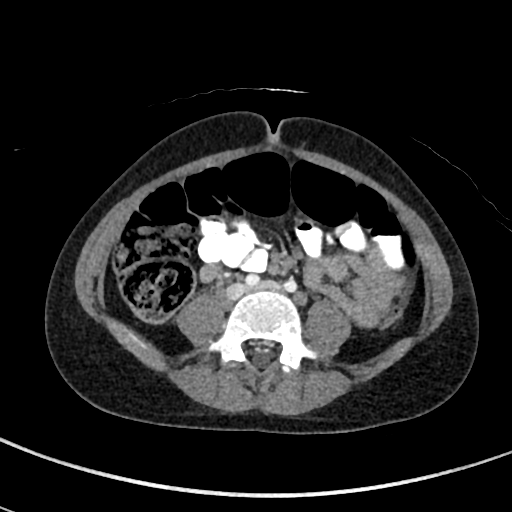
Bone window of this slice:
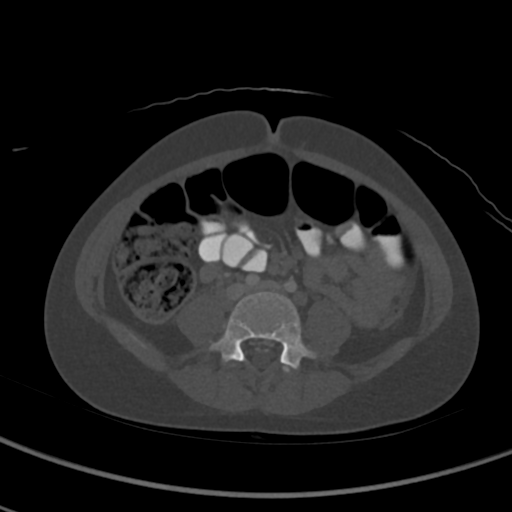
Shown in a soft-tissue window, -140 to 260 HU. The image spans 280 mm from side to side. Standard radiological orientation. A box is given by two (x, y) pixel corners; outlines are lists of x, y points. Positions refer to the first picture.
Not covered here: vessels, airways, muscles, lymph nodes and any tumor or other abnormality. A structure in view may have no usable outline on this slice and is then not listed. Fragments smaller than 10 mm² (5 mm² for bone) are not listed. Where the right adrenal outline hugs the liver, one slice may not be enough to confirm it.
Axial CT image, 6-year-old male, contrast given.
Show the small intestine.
Outline (211, 166) (219, 168) (225, 195) (245, 213) (259, 239) (273, 244) (267, 253) (266, 268) (262, 272) (245, 271) (218, 260) (206, 262) (198, 254) (203, 233) (201, 219) (188, 208) (189, 197) (183, 180) (188, 174); outline (360, 182) (367, 182) (378, 189) (401, 221) (403, 230) (399, 236) (399, 248) (407, 270) (390, 309) (370, 328) (357, 327) (332, 300) (304, 284) (302, 267) (306, 252) (294, 230) (294, 219) (298, 215) (330, 228) (347, 223) (358, 211) (356, 187).
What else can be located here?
- Large intestine: outline (170, 179) (181, 183) (187, 197) (187, 209) (200, 223) (200, 238) (189, 258) (196, 275) (196, 285) (188, 299) (171, 316) (154, 324) (137, 317) (126, 303) (112, 268) (111, 249) (120, 229) (139, 202); outline (262, 151) (280, 154) (287, 160) (290, 171) (296, 162) (303, 160) (351, 178) (355, 183) (353, 215) (337, 226) (327, 225) (300, 210) (290, 191) (287, 211) (279, 217) (260, 217) (243, 209) (226, 193) (221, 167) (230, 160); outline (404, 232) (408, 233) (418, 254) (418, 267) (415, 277) (414, 288) (407, 308) (403, 315) (390, 327) (384, 330) (379, 330) (377, 326) (391, 311) (408, 279) (408, 266) (401, 246) (401, 237)
- Bones: outline (255, 292) (277, 293) (291, 302) (299, 319) (301, 342) (314, 354) (314, 357) (302, 356) (296, 368) (289, 366) (289, 370) (285, 371) (279, 359) (283, 346) (274, 339) (249, 337) (243, 340) (240, 344) (245, 358) (243, 361) (233, 359) (224, 361) (219, 349) (210, 348) (224, 335) (228, 320) (238, 302)
- Skin surface: outline (233, 111) (252, 112) (271, 121) (311, 117) (348, 128) (385, 151) (438, 212) (469, 271) (478, 314) (477, 347) (471, 368) (459, 388) (438, 407) (400, 423) (334, 435) (186, 429) (141, 423) (102, 411) (84, 400) (61, 376) (48, 348) (44, 314) (52, 271) (71, 231) (106, 188) (158, 141) (187, 124)